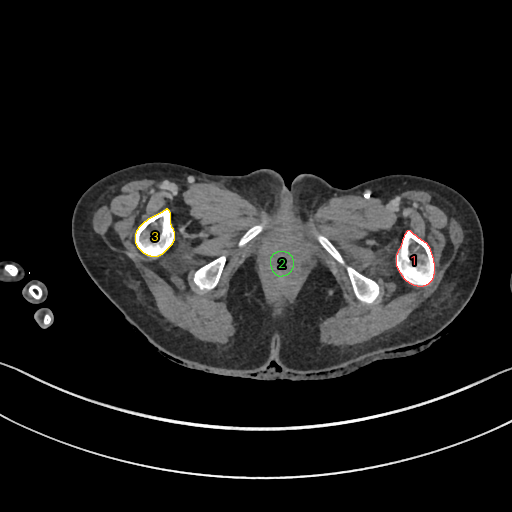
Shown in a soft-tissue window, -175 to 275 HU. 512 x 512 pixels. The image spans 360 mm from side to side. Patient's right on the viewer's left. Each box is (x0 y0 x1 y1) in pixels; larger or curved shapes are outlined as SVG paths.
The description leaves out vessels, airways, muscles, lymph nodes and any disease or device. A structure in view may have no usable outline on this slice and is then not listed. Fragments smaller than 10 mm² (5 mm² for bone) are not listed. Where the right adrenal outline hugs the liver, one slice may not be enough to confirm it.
Axial CT, 16-year-old girl, contrast given.
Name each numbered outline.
1: upper left femur
2: rectum
3: upper right femur
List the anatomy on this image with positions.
The rectum is at (270 251 293 276). Upper right femur at (135 208 174 256). The upper left femur is at (396 230 434 286). Remaining bones at outline M222 256L225 257V261L217 283L213 287H204L201 289L194 281L195 274L198 270Z; (240 226 261 245); outline M321 236L325 238L337 251L342 262L337 260L323 246L319 239Z; outline M349 267L364 277L373 281L377 285L378 294L371 302L363 301L356 295L348 273Z. Body surface (skin): outline M153 162L177 164L221 176L270 170L278 174L287 187L304 175L316 176L339 188H351L392 175L433 180L461 195L479 220L483 257L477 284L460 312L433 339L418 345L396 347L353 365L297 375H291L275 361L269 367L252 373L183 365L158 351L103 293L82 264L72 235L74 210L91 186L125 168Z.